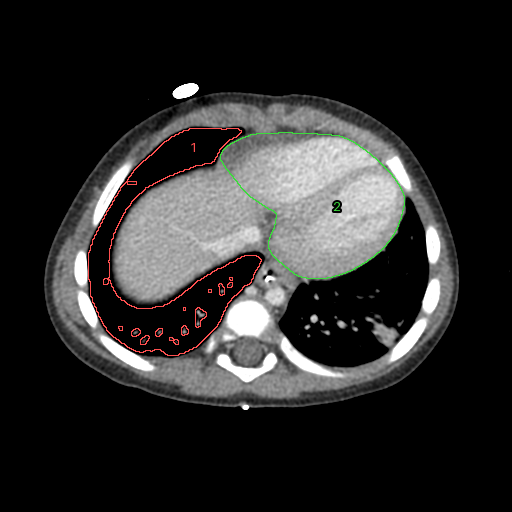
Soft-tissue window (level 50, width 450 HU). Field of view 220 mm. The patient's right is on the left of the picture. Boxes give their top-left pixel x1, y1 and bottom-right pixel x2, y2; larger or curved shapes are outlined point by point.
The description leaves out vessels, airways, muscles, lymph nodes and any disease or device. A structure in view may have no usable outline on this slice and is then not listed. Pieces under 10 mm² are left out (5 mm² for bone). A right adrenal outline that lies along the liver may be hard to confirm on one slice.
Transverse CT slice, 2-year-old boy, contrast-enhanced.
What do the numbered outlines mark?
1: right lung
2: heart
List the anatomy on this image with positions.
- Right lung: outline [189, 128, 238, 128, 241, 132, 219, 150, 211, 163, 170, 175, 146, 187, 131, 202, 113, 234, 109, 249, 108, 278, 113, 289, 122, 300, 137, 308, 162, 306, 197, 280, 241, 256, 256, 255, 261, 261, 251, 282, 231, 299, 217, 326, 196, 347, 178, 355, 167, 355, 159, 349, 139, 352, 113, 337, 98, 316, 90, 296, 88, 252, 106, 211, 133, 170, 164, 141] with a hole [198, 307, 206, 315, 197, 327, 195, 310]
- Liver: outline [218, 160, 240, 190, 267, 211, 268, 228, 263, 245, 259, 249, 242, 251, 210, 267, 160, 300, 141, 302, 130, 298, 119, 287, 114, 274, 114, 249, 125, 217, 152, 188, 190, 172, 214, 167]
- Heart: outline [278, 132, 342, 136, 369, 152, 392, 174, 403, 192, 404, 206, 394, 234, 373, 257, 339, 275, 306, 278, 294, 274, 271, 254, 268, 240, 276, 214, 240, 187, 223, 165, 220, 154, 227, 145, 242, 137]
- Spinal canal: x1=233 y1=336 x2=262 y2=366
- Esophagus: x1=255 y1=262 x2=288 y2=288
- Left lung: outline [407, 202, 411, 203, 423, 230, 427, 260, 427, 280, 411, 324, 404, 330, 403, 318, 388, 324, 379, 311, 370, 309, 361, 317, 370, 324, 367, 330, 375, 341, 385, 348, 379, 356, 354, 365, 333, 365, 306, 354, 280, 326, 294, 293, 302, 285, 309, 287, 314, 282, 339, 280, 384, 254, 400, 233, 408, 210] with a hole [374, 287, 381, 290, 374, 300, 358, 300, 354, 296] with a hole [314, 312, 326, 321, 326, 326, 332, 331, 330, 336, 321, 334, 315, 327, 310, 330, 312, 336, 305, 337, 299, 326] with a hole [335, 313, 347, 321, 353, 317, 360, 330, 340, 330, 333, 319]
- Bones: x1=74 y1=251 x2=86 y2=285; x1=78 y1=291 x2=97 y2=327; outline [126, 164, 129, 165, 127, 173, 111, 198, 100, 219, 97, 223, 94, 224, 94, 211, 100, 196, 116, 172]; outline [102, 335, 109, 338, 143, 360, 145, 360, 153, 368, 151, 370, 142, 370, 126, 363, 113, 354, 104, 345, 100, 339, 100, 336]; x1=207 y1=341 x2=214 y2=351; outline [270, 353, 272, 353, 276, 359, 273, 366, 267, 371, 249, 381, 244, 381, 217, 362, 218, 356, 224, 354, 229, 358, 230, 362, 234, 366, 243, 368, 260, 368, 263, 365, 266, 356]; x1=224 y1=335 x2=231 y2=339; x1=226 y1=300 x2=269 y2=336; outline [283, 338, 285, 338, 290, 346, 304, 358, 330, 372, 341, 375, 321, 375, 302, 369, 291, 361, 283, 351, 281, 347, 281, 341]; x1=386 y1=156 x2=410 y2=189; outline [423, 318, 426, 320, 426, 325, 414, 344, 403, 355, 397, 359, 390, 361, 390, 356, 395, 346, 413, 325, 418, 320]; x1=423 y1=279 x2=439 y2=313; x1=426 y1=226 x2=440 y2=263
- Skin surface: outline [218, 92, 303, 94, 342, 102, 389, 128, 423, 168, 453, 239, 458, 288, 453, 313, 440, 339, 416, 368, 402, 379, 364, 395, 318, 405, 252, 408, 246, 404, 241, 408, 203, 405, 169, 399, 112, 380, 80, 360, 58, 335, 45, 300, 46, 261, 56, 232, 84, 181, 105, 153, 143, 120, 168, 107]